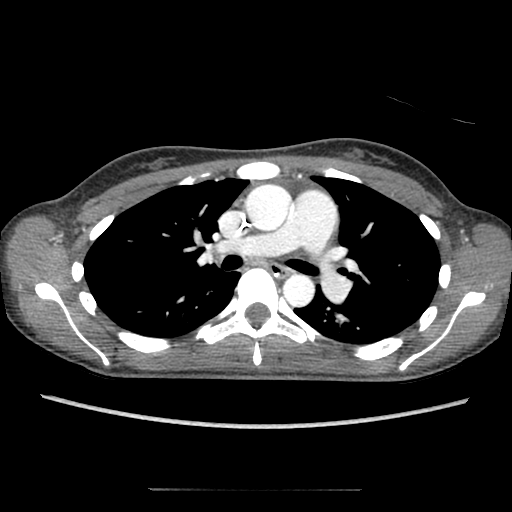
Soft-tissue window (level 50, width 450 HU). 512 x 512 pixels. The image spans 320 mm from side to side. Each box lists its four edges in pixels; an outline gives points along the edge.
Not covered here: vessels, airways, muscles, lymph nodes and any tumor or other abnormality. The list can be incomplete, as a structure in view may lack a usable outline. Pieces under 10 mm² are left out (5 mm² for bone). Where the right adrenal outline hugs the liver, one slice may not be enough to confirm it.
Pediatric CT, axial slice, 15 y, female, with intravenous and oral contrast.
Structures:
| Structure | Location |
|---|---|
| Right lung | outline (226, 176) (247, 180) (248, 185) (219, 218) (217, 231) (205, 245) (204, 256) (208, 260) (217, 260) (236, 254) (242, 259) (241, 275) (227, 305) (193, 331) (173, 338) (140, 335) (110, 322) (98, 309) (84, 281) (83, 256) (88, 246) (121, 210) (156, 190) (171, 184) (191, 184); area 72.3 cm² |
| Right breast | outline (160, 146) (182, 146) (191, 148) (207, 155) (209, 158) (202, 161) (145, 171) (132, 175) (103, 192) (97, 189) (102, 175) (113, 161) (138, 150); area 8.7 cm² |
| Vertebral canal | outline (256, 302) (264, 304) (270, 312) (270, 316) (267, 320) (259, 326) (252, 325) (245, 318) (246, 309) |
| Esophagus | outline (267, 263) (274, 263) (282, 266) (289, 271) (289, 275) (284, 279) (276, 280) (268, 271); area 1.1 cm² |
| Left lung | outline (318, 178) (347, 180) (377, 192) (415, 215) (433, 240) (439, 256) (435, 290) (419, 316) (402, 329) (380, 337) (359, 337) (353, 333) (348, 338) (332, 337) (296, 312) (309, 305) (319, 293) (325, 300) (323, 313) (326, 316) (331, 313) (340, 329) (351, 320) (335, 307) (346, 301) (354, 286) (352, 276) (360, 277) (368, 285) (371, 283) (358, 262) (350, 256) (350, 249) (340, 242) (340, 206) with a hole (370, 221) (374, 222) (372, 230) (360, 239) (359, 235); area 48.9 cm² |
| Left breast | outline (349, 140) (374, 142) (401, 152) (410, 162) (414, 170) (414, 175) (412, 176) (360, 161) (320, 155) (321, 152); area 6.7 cm² |
| Bone | outline (43, 282) (51, 285) (56, 290) (77, 331) (104, 355) (107, 359) (107, 363) (104, 363) (100, 354) (96, 350) (89, 347) (80, 339) (71, 325) (63, 308) (56, 301) (51, 299) (43, 299) (37, 294) (36, 285); left=72, top=262, right=83, bottom=280; left=80, top=292, right=95, bottom=313; outline (107, 216) (112, 217) (111, 222) (98, 236) (92, 239) (90, 237) (91, 230) (96, 224); outline (122, 332) (128, 332) (147, 338) (156, 338) (164, 340) (167, 343) (167, 347) (160, 351) (153, 352) (138, 351) (129, 346) (120, 338) (119, 335); left=183, top=177, right=193, bottom=183; outline (253, 268) (261, 268) (270, 275) (278, 296) (317, 333) (312, 340) (298, 342) (280, 333) (270, 333) (255, 338) (237, 332) (209, 343) (197, 336) (203, 326) (214, 326) (233, 315) (232, 312) (221, 316) (238, 295) (237, 287) (241, 277) with a hole (254, 302) (263, 303) (270, 311) (270, 316) (258, 330) (255, 330) (244, 316) (246, 308); outline (252, 162) (268, 162) (274, 164) (278, 168) (278, 172) (273, 177) (266, 179) (249, 179) (241, 177) (238, 174) (238, 170) (242, 166); left=253, top=344, right=261, bottom=364; left=326, top=168, right=357, bottom=180; outline (387, 338) (398, 338) (401, 341) (401, 344) (389, 354) (377, 359) (363, 359) (357, 355) (357, 352) (361, 347) (373, 344); outline (469, 292) (481, 292) (484, 294) (484, 298) (480, 303) (476, 305) (469, 305) (463, 308) (455, 316) (451, 323) (451, 328) (449, 332) (435, 345) (424, 351) (411, 361) (405, 368) (402, 369) (400, 366) (403, 362) (414, 354) (424, 351) (442, 334) (452, 320) (463, 297); left=420, top=215, right=439, bottom=238; outline (432, 306) (436, 309) (435, 317) (431, 323) (425, 329) (422, 330) (420, 329) (420, 319) (424, 312); left=439, top=265, right=450, bottom=287 |
| Body surface (skin) | outline (328, 138) (369, 140) (400, 150) (427, 167) (459, 200) (496, 216) (510, 227) (510, 298) (496, 337) (480, 353) (448, 371) (405, 383) (133, 381) (101, 377) (62, 361) (34, 345) (11, 321) (1, 297) (1, 228) (24, 209) (65, 194) (112, 160) (144, 148) (200, 146) (251, 150) |